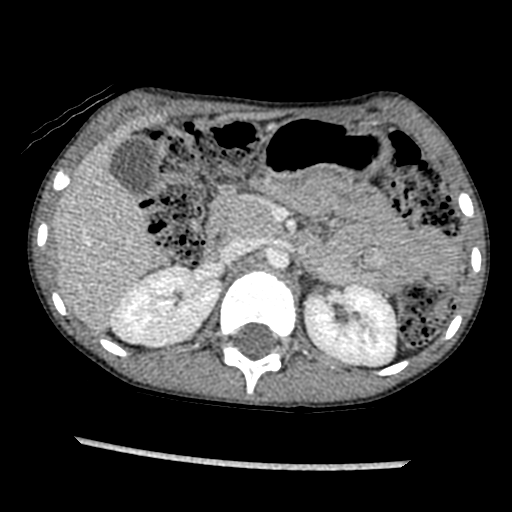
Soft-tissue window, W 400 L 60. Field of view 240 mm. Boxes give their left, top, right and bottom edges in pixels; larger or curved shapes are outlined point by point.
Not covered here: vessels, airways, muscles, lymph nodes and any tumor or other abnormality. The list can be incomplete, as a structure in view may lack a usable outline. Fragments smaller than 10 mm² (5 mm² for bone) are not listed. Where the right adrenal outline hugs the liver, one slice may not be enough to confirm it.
CT, axial slice, male aged 5.
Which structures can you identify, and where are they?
| Organ or tissue | Where |
|---|---|
| Vertebral canal | left=236, top=323, right=274, bottom=359 |
| Liver | outline (142, 117) (158, 119) (117, 142) (108, 153) (106, 166) (112, 179) (141, 205) (147, 235) (164, 252) (165, 259) (123, 293) (109, 312) (104, 329) (94, 329) (74, 314) (60, 287) (53, 247) (54, 221) (74, 170) (84, 156) (114, 129); outline (276, 109) (288, 109) (288, 111) (281, 116) (271, 118) (233, 119) (224, 122) (216, 121) (216, 117) (225, 112) (255, 112) |
| Gallbladder | left=109, top=138, right=154, bottom=190 |
| Stomach | outline (300, 116) (327, 118) (352, 129) (380, 132) (388, 141) (387, 153) (376, 166) (363, 173) (352, 173) (328, 163) (319, 164) (294, 177) (273, 173) (263, 160) (268, 138) (279, 124) |
| Pancreas | left=232, top=200, right=277, bottom=237; outline (325, 246) (338, 251) (362, 270) (388, 270) (396, 273) (400, 278) (399, 285) (393, 293) (386, 294) (364, 282) (353, 281) (348, 284) (338, 284) (329, 281) (320, 274) (314, 265) (317, 253) |
| Duodenum | left=208, top=185, right=237, bottom=253; left=297, top=229, right=323, bottom=247 |
| Small bowel | outline (321, 168) (370, 181) (409, 227) (428, 228) (459, 237) (464, 245) (462, 278) (445, 284) (370, 266) (333, 246) (330, 217) (305, 217) (244, 188) (248, 177) (256, 172) (294, 178) |
| Large bowel | outline (210, 113) (217, 124) (238, 120) (259, 122) (266, 127) (267, 136) (261, 149) (262, 166) (250, 172) (240, 184) (225, 182) (218, 188) (207, 212) (204, 258) (199, 265) (189, 266) (173, 258) (148, 232) (146, 211) (136, 194) (147, 191) (154, 184) (157, 172) (153, 150) (143, 134) (168, 118); outline (392, 123) (413, 135) (446, 174) (460, 211) (460, 233) (409, 224) (375, 183) (375, 172) (392, 151) (385, 131); outline (406, 281) (452, 287) (458, 295) (457, 306) (444, 328) (428, 344) (414, 351) (406, 349) (401, 344) (398, 333) (396, 292) (399, 286) |
| Right kidney | outline (171, 266) (188, 269) (198, 280) (216, 279) (220, 283) (219, 295) (197, 330) (182, 341) (162, 346) (133, 345) (120, 339) (109, 324) (110, 313) (116, 304) (138, 281) (160, 268) |
| Left kidney | outline (348, 285) (374, 290) (392, 309) (395, 349) (393, 357) (382, 365) (340, 361) (320, 350) (306, 330) (303, 313) (306, 294) (315, 286) (339, 292) |
| Bone | left=37, top=223, right=47, bottom=246; left=52, top=293, right=65, bottom=314; left=54, top=171, right=69, bottom=189; left=100, top=339, right=126, bottom=356; outline (254, 271) (274, 276) (291, 293) (295, 319) (290, 332) (283, 337) (275, 333) (268, 325) (256, 321) (245, 323) (232, 333) (222, 333) (220, 311) (224, 297) (237, 280); outline (229, 346) (237, 349) (242, 355) (252, 361) (261, 359) (271, 353) (276, 353) (279, 355) (280, 366) (275, 371) (267, 370) (263, 372) (258, 377) (251, 393) (248, 393) (244, 373) (238, 367) (234, 365) (228, 365) (224, 361) (224, 348) (227, 348); left=378, top=361, right=407, bottom=375; left=445, top=315, right=461, bottom=339; left=458, top=193, right=473, bottom=216; left=471, top=247, right=481, bottom=271 |
| Body surface (skin) | outline (136, 87) (286, 102) (326, 101) (389, 91) (421, 106) (440, 125) (463, 161) (478, 192) (488, 227) (490, 258) (485, 292) (471, 327) (456, 349) (424, 376) (382, 399) (346, 407) (281, 410) (210, 405) (140, 389) (111, 375) (80, 352) (53, 324) (34, 288) (27, 256) (30, 215) (46, 173) (82, 121) (108, 96) |